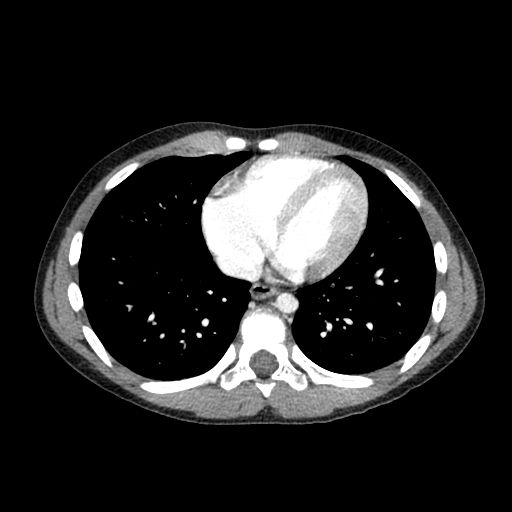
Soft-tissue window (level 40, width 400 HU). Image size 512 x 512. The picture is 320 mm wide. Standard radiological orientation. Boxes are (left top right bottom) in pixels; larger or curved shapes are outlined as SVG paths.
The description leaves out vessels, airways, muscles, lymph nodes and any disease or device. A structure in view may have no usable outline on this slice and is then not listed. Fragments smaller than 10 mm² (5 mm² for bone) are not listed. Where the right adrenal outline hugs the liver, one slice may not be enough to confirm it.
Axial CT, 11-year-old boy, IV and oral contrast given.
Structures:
| Organ or tissue | Where |
|---|---|
| Spinal canal | (252 353 277 376) |
| Right lung | outline M237 152L249 155L216 180L203 198L199 211V229L211 261L224 276L249 285V299L237 330L217 361L200 373L173 378L139 373L119 361L106 348L90 322L80 287V257L86 229L102 201L137 170L171 156L201 158L229 156Z with a hole M124 303H134L135 305L128 312Z with a hole M152 310L156 314V326L145 323Z with a hole M203 317L210 320L206 328L199 324Z with a hole M181 338L188 344L180 356L181 345L177 342Z; 102.2 cm² |
| Left lung | outline M347 158L375 169L410 202L429 239L435 267L429 314L417 338L396 359L362 371H333L318 364L300 348L292 331L300 307L299 290L321 282L335 272L354 251L368 225V188L361 175L346 162Z with a hole M384 265L386 268L381 277L385 285L377 286L371 281V276Z with a hole M344 316L354 321L345 330L341 328Z with a hole M324 319L331 321L334 328L321 338L319 333L325 327Z with a hole M368 320L374 324L371 333L363 324Z; 64.8 cm² |
| Heart | outline M270 154L336 160L356 172L365 188L366 218L355 246L334 270L312 283L281 285L230 277L215 263L202 229L203 205L217 182L248 160Z; 69.0 cm² |
| Esophagus | (250 283 276 299); 1.4 cm² |
| Bones | (68 283 82 310); (69 233 81 264); outline M84 326L89 328L94 333L102 345L109 359L110 365L105 363L90 345L83 332Z; outline M134 163L137 165L127 176L112 187H106V184L115 174L126 166Z; outline M232 345L235 350V357L213 381L208 380L184 390L163 394L150 392L141 386L142 384L148 382H171L200 376L212 369Z; outline M252 313L276 316L282 322L284 338L281 343L287 350L288 361L306 378V386L303 389L298 390L282 379L272 378V374L279 367V363L276 356L264 348L255 351L249 358L248 364L255 374L254 378L242 380L230 389H225L221 385L224 372L228 368L234 367L239 360V351L244 342L242 324Z; (226 138 245 149); (256 382 274 396); (259 140 277 149); outline M294 346H296L309 360L325 370L337 374L361 376L368 378L372 382L365 387L356 388H345L333 384L316 383L312 380L308 373L292 358V349Z; outline M386 170H389L397 175L412 189L419 199L418 206L413 203L394 183L387 174Z; outline M424 336H429V343L424 352L409 368L402 371L401 369L404 364L406 354Z; (432 291 446 321); (434 242 447 272) |
| Skin surface | outline M184 122H215L245 128L288 124L336 126L378 140L415 163L438 190L465 234L483 279V313L463 350L431 378L393 401L341 419L300 425H209L183 421L130 403L80 374L50 344L36 316V273L50 233L69 196L95 164L139 136Z |